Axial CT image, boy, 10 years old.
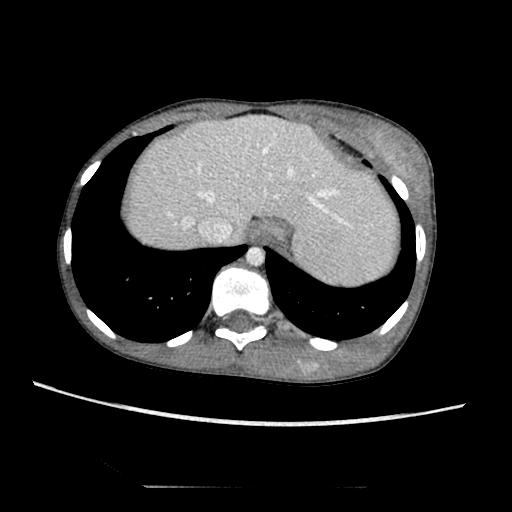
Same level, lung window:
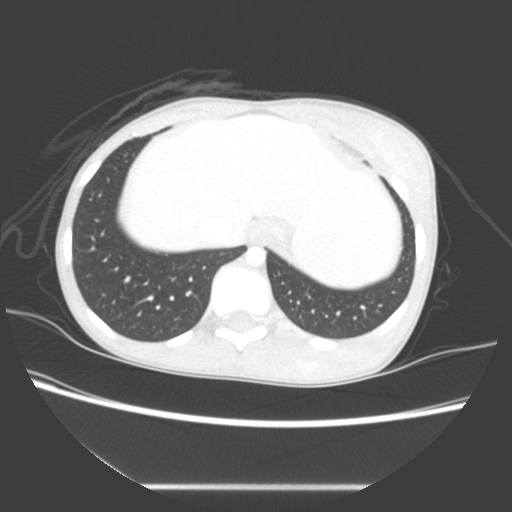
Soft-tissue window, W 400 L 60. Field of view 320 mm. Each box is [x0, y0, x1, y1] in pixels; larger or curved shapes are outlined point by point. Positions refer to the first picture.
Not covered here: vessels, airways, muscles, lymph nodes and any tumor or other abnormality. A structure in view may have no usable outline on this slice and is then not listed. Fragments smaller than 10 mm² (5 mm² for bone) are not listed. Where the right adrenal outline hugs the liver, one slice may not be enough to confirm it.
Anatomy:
Right lung at outline 146,135 152,137 127,172 117,208 117,219 127,235 140,246 161,252 245,248 238,257 224,263 215,272 209,302 201,318 190,329 164,341 138,341 117,333 86,304 72,270 72,221 84,187 112,151 127,140; 61.3 cm². The liver is at outline 248,115 264,115 304,124 340,163 366,173 380,186 391,204 397,225 395,252 385,272 367,281 354,242 339,227 322,225 295,247 294,227 271,215 251,215 243,241 233,245 169,249 144,243 133,234 126,221 125,200 132,176 147,149 198,122; 106.0 cm². Spinal canal at outline 236,309 245,309 252,314 254,318 254,323 251,327 242,331 235,330 230,327 227,321 228,316 232,311. Esophagus: outline 254,221 259,221 263,224 265,228 265,239 259,243 253,243 249,241 247,238 248,228; 1.4 cm². The stomach is at outline 265,218 281,222 287,227 288,231 284,242 275,241 269,238 267,226 263,220; 1.6 cm². Left lung at outline 386,184 403,201 413,221 415,265 406,297 382,323 361,335 332,339 305,331 286,316 272,294 266,272 266,251 269,249 304,274 331,288 353,290 388,277 402,251 402,221; 31.2 cm². The spleen is at outline 323,227 339,228 348,237 361,267 364,278 361,284 353,286 329,284 309,273 296,261 295,256 302,243; 11.4 cm². Bones at [63, 230, 70, 263]; [81, 162, 99, 184]; outline 88,310 109,328 113,333 114,337 110,337 93,323 88,317; [168, 331, 191, 346]; outline 229,268 241,268 253,272 265,281 268,306 263,313 255,313 242,307 237,307 222,315 218,315 212,303 214,283 216,278; outline 260,326 262,326 266,331 265,334 257,340 249,341 241,349 238,349 231,340 220,337 215,333 216,330 220,328 225,328 236,333 243,333 249,332; outline 312,338 324,339 335,343 336,346 331,350 319,350 310,343 310,340; outline 405,302 407,302 406,310 398,321 385,333 380,333 382,326; [392, 176, 408, 199]; outline 418,225 423,230 425,236 425,250 420,260 418,259 416,252 416,227. Skin surface at outline 194,98 250,102 307,98 342,102 370,110 399,124 426,151 435,190 436,237 431,273 409,335 395,355 374,374 344,383 299,386 173,373 132,363 109,351 90,335 74,314 62,284 57,250 60,229 80,173 137,119 168,104.